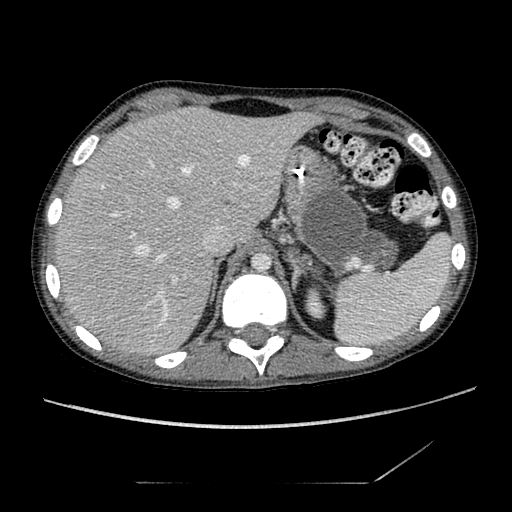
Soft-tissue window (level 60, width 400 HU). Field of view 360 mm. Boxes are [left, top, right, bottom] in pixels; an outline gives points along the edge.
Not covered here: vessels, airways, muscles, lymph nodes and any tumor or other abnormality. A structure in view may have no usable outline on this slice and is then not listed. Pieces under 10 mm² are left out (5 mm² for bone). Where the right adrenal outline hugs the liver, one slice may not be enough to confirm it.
Axial CT image, boy aged 14, IV and oral contrast given.
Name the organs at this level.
Spinal canal, liver, spleen, stomach, pancreas, large intestine, right adrenal gland, left adrenal gland and left kidney.
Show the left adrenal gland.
Outline 290,254 293,254 295,256 297,263 307,274 302,274 299,277 298,284 295,290 292,290 291,287 293,271 286,258.
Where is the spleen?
Outline 439,233 447,234 451,240 449,270 443,289 425,314 405,332 384,341 352,344 340,340 334,331 338,286 353,276 394,272.
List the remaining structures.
- Spinal canal: [242, 323, 267, 344]
- Liver: outline 189,106 204,106 218,112 256,118 301,110 321,119 287,152 275,205 258,222 253,239 233,246 213,260 203,309 184,341 174,349 156,355 126,353 110,346 81,325 67,305 56,254 60,218 72,181 109,137 140,120
- Stomach: outline 300,145 312,148 325,160 333,172 334,181 330,185 316,188 305,197 299,209 296,222 294,222 289,215 285,200 283,171 288,155 294,148
- Pancreas: outline 327,187 341,190 352,197 363,213 367,228 384,233 392,239 396,247 391,266 364,265 359,257 354,257 344,267 337,268 320,260 307,246 298,230 302,208 312,193
- Large intestine: outline 324,126 372,140 390,138 401,144 406,149 407,160 424,166 429,173 441,214 440,223 425,228 418,222 404,224 393,217 389,213 393,183 391,181 379,188 358,185 340,154 326,151 317,142 315,134
- Right adrenal gland: outline 219,257 225,258 220,262 219,265 213,304 209,304 213,287 215,261
- Left kidney: [305, 286, 325, 318]
- Bones: [45, 265, 60, 297]; [48, 198, 62, 224]; outline 91,136 96,136 98,139 93,151 82,163 75,164 73,162 73,159 78,148 85,140; outline 76,326 81,326 95,337 99,342 101,349 94,349 84,342 76,333; [155, 351, 186, 368]; outline 246,274 268,276 277,283 285,297 286,307 283,320 272,325 259,321 251,321 241,327 226,324 223,318 223,301 226,290 235,280; outline 272,336 278,336 282,338 283,343 267,359 263,371 261,373 258,371 255,364 248,357 232,351 228,345 233,338 236,338 243,340 252,349 259,350 267,343 267,341; [335, 346, 372, 360]; outline 413,133 417,134 427,144 430,152 429,155 422,155 408,142 409,136; outline 434,306 439,307 439,313 437,318 429,327 421,331 419,325 422,318; [441, 186, 455, 207]; [451, 244, 465, 269]
- Skin surface: outline 160,80 258,88 356,90 388,102 426,130 461,179 471,202 477,230 473,278 459,311 444,333 422,352 371,375 263,391 191,391 158,387 102,369 74,353 51,326 34,287 30,254 36,211 58,163 84,128 123,93